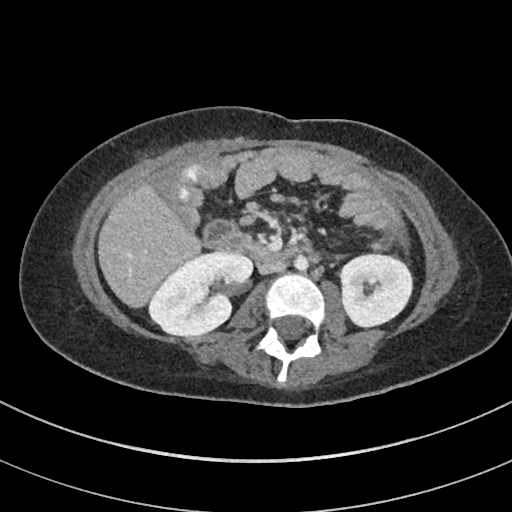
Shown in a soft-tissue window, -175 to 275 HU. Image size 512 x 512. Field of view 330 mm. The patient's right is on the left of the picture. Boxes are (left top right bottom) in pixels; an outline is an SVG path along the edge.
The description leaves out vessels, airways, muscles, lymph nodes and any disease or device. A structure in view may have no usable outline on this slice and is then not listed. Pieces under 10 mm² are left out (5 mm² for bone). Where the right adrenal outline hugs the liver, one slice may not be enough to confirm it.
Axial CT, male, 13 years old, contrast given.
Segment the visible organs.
| Label | Position |
|---|---|
| Liver | outline M144 184L151 186L176 218L199 240L201 248L169 272L142 306L135 307L121 299L110 286L100 264L98 248L100 233L110 211L129 192Z |
| Right kidney | outline M218 252L239 254L252 263L251 273L245 280L235 281L223 275L208 287L206 298L222 294L229 300V316L200 334L178 335L166 332L149 312L155 292L172 273L190 260Z |
| Gallbladder | (160 181 174 197) |
| Small bowel | outline M265 148L313 152L362 174L371 181L379 201L393 219V230L383 232L368 225H358L352 217H342L338 212L349 191L340 185L323 184L313 173L300 182L285 178L278 170L274 179L249 197L240 198L235 188L238 163L218 187L199 188L202 202L197 208L200 221L195 231L179 218L173 204L175 181L184 168L205 160Z; (368 241 385 251) |
| Duodenum | outline M215 219H223L233 222L240 229L248 243L254 248L260 250L278 252L297 244L304 245L308 247L309 250L296 252L283 260L261 262L242 253L213 249L204 242L203 230L210 221Z |
| Pancreas | outline M247 234L259 244L265 246L266 249L253 245L249 241L246 235Z |
| Left kidney | outline M366 254L386 255L401 261L408 268L412 280L411 292L401 310L374 326H361L353 322L342 300V269L351 260Z |
| Bone | outline M270 328H272L275 331L278 341L288 354H292L299 347L302 346L311 335H316L320 351L311 357L301 356L290 360L287 365L285 380L279 381L278 376L282 369L283 362L274 355H271L266 352L263 348L258 347Z; outline M285 277L304 278L310 281L321 294L323 301V317L317 327L310 319L298 313H288L275 317L270 316V310L267 304L268 292L279 278Z |
| Body surface (skin) | outline M210 106L256 108L296 120H354L376 126L412 143L463 189L510 246V326L483 353L430 379L380 395L317 407H271L143 391L100 377L60 355L40 338L28 321L18 282L24 243L42 202L73 164L105 140L154 118Z |